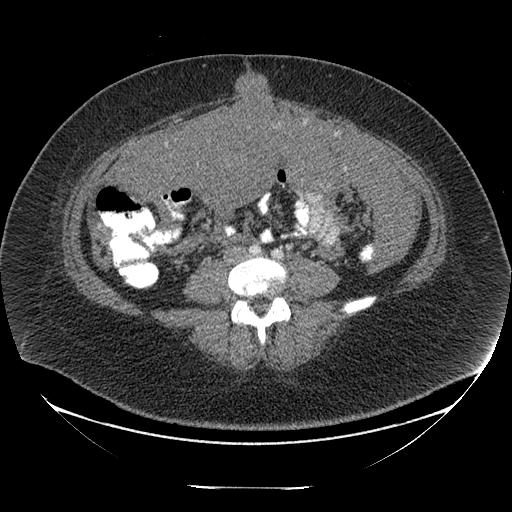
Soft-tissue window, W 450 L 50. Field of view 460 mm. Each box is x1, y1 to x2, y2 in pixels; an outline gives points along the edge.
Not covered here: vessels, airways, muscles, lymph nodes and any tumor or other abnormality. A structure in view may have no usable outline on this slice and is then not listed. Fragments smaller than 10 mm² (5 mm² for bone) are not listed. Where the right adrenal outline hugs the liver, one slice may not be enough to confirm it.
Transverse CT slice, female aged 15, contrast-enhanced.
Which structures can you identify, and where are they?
Large bowel: outline [115, 183, 145, 204, 154, 217, 155, 227, 143, 236, 151, 258, 158, 268, 158, 278, 153, 285, 146, 288, 131, 287, 119, 276, 108, 253, 107, 237, 100, 227, 93, 206, 97, 191]; x1=358 y1=242 x2=376 y2=263; area 38.4 cm². Small bowel at outline [176, 187, 187, 187, 192, 191, 194, 196, 186, 208, 186, 214, 180, 236, 165, 248, 159, 251, 154, 251, 145, 235, 155, 231, 164, 221, 164, 212, 160, 203, 160, 198, 166, 191]; x1=221 y1=224 x2=237 y2=235; x1=256 y1=190 x2=271 y2=213; x1=258 y1=227 x2=274 y2=244; x1=275 y1=167 x2=288 y2=185; outline [299, 191, 315, 191, 323, 195, 339, 208, 341, 217, 351, 227, 350, 238, 345, 243, 338, 259, 329, 260, 323, 257, 319, 252, 319, 245, 313, 239, 281, 239, 280, 235, 292, 228, 294, 210, 297, 206, 295, 193]; area 43.0 cm². Bone at x1=228 y1=258 x2=285 y2=295; outline [277, 297, 282, 298, 286, 302, 290, 310, 290, 316, 287, 320, 274, 321, 266, 326, 264, 328, 266, 336, 263, 343, 261, 342, 258, 336, 258, 330, 254, 325, 249, 323, 233, 321, 231, 314, 232, 309, 237, 301, 240, 300, 246, 302, 248, 308, 252, 312, 259, 318, 263, 318, 272, 305, 273, 300]; outline [368, 297, 374, 299, 368, 306, 349, 313, 344, 309, 348, 303]. Body surface (skin): outline [209, 54, 285, 54, 348, 66, 407, 94, 446, 129, 467, 158, 490, 202, 511, 262, 511, 287, 500, 332, 487, 364, 477, 377, 392, 411, 351, 423, 299, 431, 225, 431, 184, 427, 136, 415, 22, 357, 2, 296, 0, 241, 13, 198, 32, 163, 59, 126, 103, 88, 162, 62].